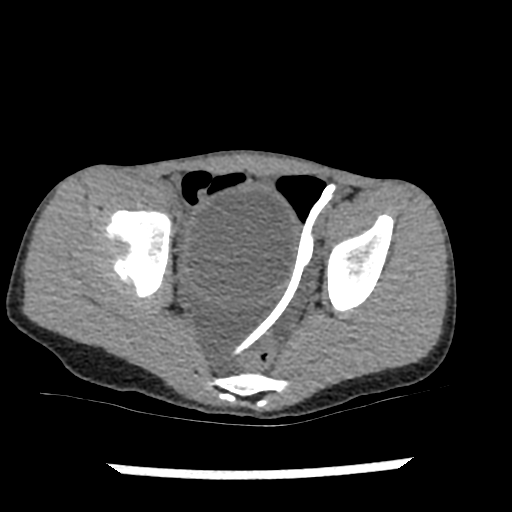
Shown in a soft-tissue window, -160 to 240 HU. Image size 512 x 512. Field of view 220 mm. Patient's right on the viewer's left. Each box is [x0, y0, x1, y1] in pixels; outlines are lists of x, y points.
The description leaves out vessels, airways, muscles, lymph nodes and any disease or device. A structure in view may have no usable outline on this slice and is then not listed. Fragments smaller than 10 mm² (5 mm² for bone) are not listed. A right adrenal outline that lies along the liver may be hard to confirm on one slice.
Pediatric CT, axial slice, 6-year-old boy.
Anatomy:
Small intestine at outline 192,169 206,169 212,173 243,171 248,173 253,179 247,183 216,191 207,196 195,207 190,208 181,200 178,187 170,176 175,172. Urinary bladder: outline 249,184 260,184 273,190 290,208 298,224 296,254 291,275 274,302 253,312 228,313 201,303 191,294 182,275 181,250 188,222 201,203 219,192. Rectum at [237, 331, 276, 372]. The large intestine is at outline 286,173 315,174 327,182 319,198 311,207 307,219 303,224 300,223 288,202 274,187 274,180 281,174. The skeleton is at outline 120,210 157,212 166,216 169,221 165,269 159,286 146,296 139,295 134,282 130,278 122,278 115,269 116,262 123,259 130,251 130,246 126,241 108,233 112,217; outline 245,374 255,374 274,380 280,380 284,383 284,386 280,390 266,389 249,394 235,394 232,399 225,399 222,396 227,391 218,384 218,380 222,378 240,376; outline 383,215 392,220 392,229 377,281 367,297 359,304 345,310 337,309 328,294 330,255 336,246 361,235. The outer skin contour is at outline 234,150 273,152 318,166 401,180 429,197 443,221 451,246 455,270 455,325 445,356 426,377 405,387 295,417 248,419 210,415 86,381 16,326 5,304 14,262 36,209 59,182 92,166 138,165.